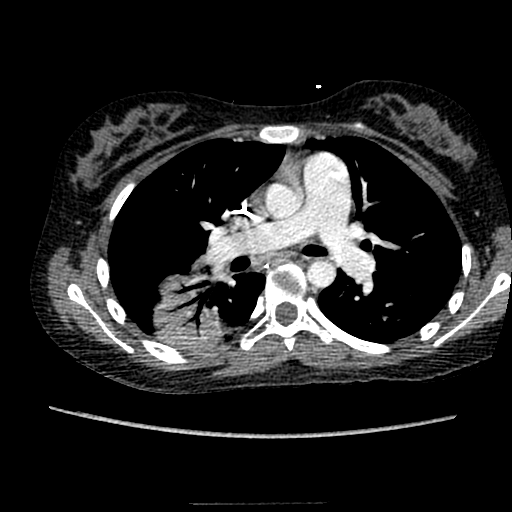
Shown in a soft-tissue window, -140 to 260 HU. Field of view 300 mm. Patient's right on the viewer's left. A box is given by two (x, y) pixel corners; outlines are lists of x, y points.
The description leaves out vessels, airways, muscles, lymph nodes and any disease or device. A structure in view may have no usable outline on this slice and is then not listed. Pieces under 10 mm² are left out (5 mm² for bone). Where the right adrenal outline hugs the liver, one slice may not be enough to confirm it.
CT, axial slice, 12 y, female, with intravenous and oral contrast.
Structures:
Spinal canal: (275, 303)-(296, 323). The right lung is at outline (210, 140) (281, 146) (283, 156) (264, 181) (232, 209) (226, 207) (222, 211) (217, 223) (206, 219) (197, 222) (207, 233) (205, 248) (185, 272) (168, 273) (155, 286) (155, 301) (148, 311) (141, 314) (150, 327) (145, 331) (126, 310) (112, 283) (108, 248) (116, 218) (129, 196) (145, 179) (179, 154); (215, 273)-(263, 321); (232, 258)-(248, 271). Left lung: (304, 246)-(324, 255); outline (328, 138) (362, 138) (394, 156) (433, 193) (457, 234) (461, 263) (449, 295) (432, 317) (402, 337) (383, 343) (363, 339) (337, 325) (320, 306) (320, 295) (336, 280) (340, 271) (359, 289) (353, 297) (355, 302) (364, 300) (373, 292) (374, 273) (378, 271) (374, 254) (376, 247) (390, 250) (393, 255) (400, 250) (409, 253) (399, 243) (383, 239) (365, 227) (363, 215) (382, 200) (368, 198) (368, 180) (361, 173) (358, 161) (353, 160) (361, 187) (359, 206) (344, 156) (307, 145) (310, 140) with a hole (420, 231) (425, 233) (420, 238) (412, 242) (408, 240); (363, 241)-(370, 249). The esophagus is at (261, 253)-(288, 268). Right breast at outline (154, 91) (207, 96) (225, 102) (231, 110) (217, 127) (168, 143) (145, 157) (112, 187) (94, 209) (77, 212) (62, 205) (54, 195) (55, 177) (64, 147) (73, 133) (102, 107) (128, 96). The left breast is at outline (370, 80) (427, 88) (450, 99) (470, 116) (500, 181) (501, 198) (494, 209) (484, 210) (472, 204) (442, 171) (397, 138) (367, 123) (332, 118) (324, 113) (325, 101) (351, 85). The skeleton is at outline (71, 284) (75, 284) (80, 289) (86, 303) (100, 318) (112, 334) (117, 339) (132, 348) (133, 351) (129, 352) (115, 342) (104, 331) (88, 309) (70, 299) (67, 293) (67, 289); (97, 259)-(108, 286); (107, 299)-(125, 323); outline (129, 184) (133, 185) (131, 191) (117, 213) (114, 217) (110, 219) (110, 211) (113, 203) (121, 191); outline (145, 340) (161, 343) (173, 348) (184, 361) (181, 363) (168, 363) (157, 358) (146, 349) (144, 345); outline (270, 272) (272, 273) (272, 282) (287, 295) (294, 297) (299, 295) (305, 302) (311, 298) (321, 313) (338, 328) (361, 340) (384, 345) (387, 351) (379, 354) (364, 352) (334, 337) (331, 341) (325, 342) (318, 334) (308, 329) (299, 329) (288, 337) (294, 339) (293, 347) (290, 350) (284, 343) (286, 338) (277, 333) (267, 333) (256, 340) (249, 349) (243, 349) (241, 347) (243, 338) (249, 340) (264, 332) (266, 324) (271, 322) (269, 316) (251, 331) (266, 315) (266, 308) (264, 307) (257, 316) (252, 317) (259, 297) (263, 298) (263, 305) (266, 304) (265, 289) (267, 276) with a hole (283, 301) (295, 304) (298, 312) (297, 318) (285, 327) (275, 320) (275, 307); (260, 126)-(298, 142); (278, 263)-(305, 288); (421, 323)-(438, 340); outline (502, 272) (509, 276) (508, 287) (490, 297) (464, 325) (435, 346) (434, 343) (436, 340) (459, 325) (477, 309) (490, 293) (497, 276); (449, 292)-(463, 313); (462, 246)-(470, 275). The outer skin contour is at outline (362, 80) (411, 82) (448, 96) (469, 115) (485, 143) (510, 211) (511, 283) (510, 302) (493, 348) (483, 361) (420, 383) (374, 380) (347, 385) (239, 388) (177, 395) (137, 389) (105, 377) (73, 359) (50, 338) (32, 304) (30, 273) (50, 203) (58, 157) (70, 135) (93, 112) (120, 98) (161, 90) (201, 94) (238, 104) (302, 104).